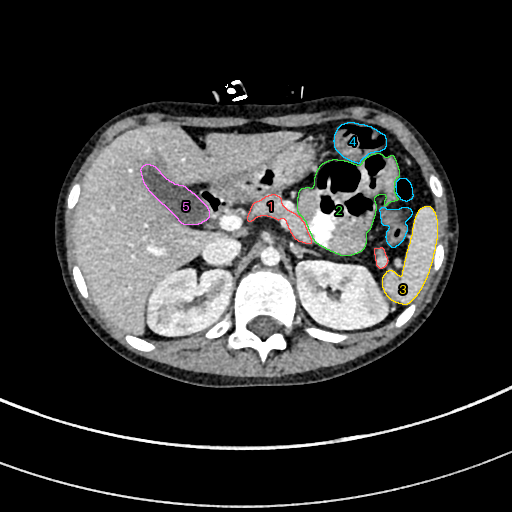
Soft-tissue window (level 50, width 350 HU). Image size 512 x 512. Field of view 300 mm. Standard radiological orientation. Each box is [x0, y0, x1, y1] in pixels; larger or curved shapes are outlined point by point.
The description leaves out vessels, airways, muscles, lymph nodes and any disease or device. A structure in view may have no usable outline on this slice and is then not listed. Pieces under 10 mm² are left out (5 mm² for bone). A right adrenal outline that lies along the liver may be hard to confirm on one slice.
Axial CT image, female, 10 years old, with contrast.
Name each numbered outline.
1: pancreas
2: small intestine
3: spleen
4: large intestine
5: gallbladder
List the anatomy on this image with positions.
Liver at outline 159,123 177,124 202,150 206,147 204,137 211,132 298,132 301,135 264,163 231,176 181,184 167,177 152,163 143,163 139,167 144,187 179,224 193,230 216,232 225,238 209,241 192,259 153,285 145,300 143,333 137,335 114,327 94,306 76,259 72,228 85,178 98,156 122,133; 71.3 cm². Gallbladder at outline 145,164 155,166 167,179 175,184 185,186 194,193 207,206 209,217 198,224 181,223 144,184 140,169; 6.9 cm². The right kidney is at outline 185,268 196,270 198,282 202,273 207,270 225,269 230,272 233,281 230,301 216,321 199,331 180,336 160,335 146,322 149,297 162,279; 16.1 cm². The duodenum is at outline 204,188 210,189 229,200 227,208 216,217 211,216 209,206 200,196 200,191; 1.7 cm². The stomach is at outline 297,141 310,144 314,149 315,158 308,173 287,187 270,192 248,203 235,202 211,188 210,184 220,178 232,178 262,166 287,145; 10.7 cm². The pancreas is at outline 271,194 279,196 281,198 282,204 288,210 295,213 301,218 311,238 311,243 305,243 295,239 290,232 286,221 283,218 278,220 270,216 261,215 251,221 247,220 247,216 252,204; [374, 247, 388, 268]; 5.1 cm². Spinal canal: outline 262,316 269,318 274,323 273,331 267,336 258,335 252,328 255,320. The left kidney is at outline 305,260 364,266 388,304 387,315 373,325 358,329 334,329 318,323 304,309 298,294 295,268 298,262; 17.6 cm². Small intestine: outline 375,153 394,156 399,169 399,176 394,182 398,199 384,205 385,195 377,195 374,198 375,215 366,233 364,248 351,255 340,255 312,238 306,222 297,211 298,192 301,188 313,186 316,171 322,163 337,159 359,165; 23.9 cm². The large intestine is at outline 347,122 371,126 384,134 386,138 385,148 380,151 369,153 359,163 343,157 335,149 333,140 337,128 341,124; outline 381,207 385,207 387,209 398,209 401,207 408,207 412,211 411,216 405,222 407,225 407,231 405,236 403,240 395,247 391,247 386,241 386,231 389,227 381,223 379,211; outline 399,178 406,178 411,184 413,196 411,199 407,201 400,199 396,193 396,181; 9.7 cm². The spleen is at outline 424,206 430,206 436,215 437,239 435,250 429,272 421,289 409,303 402,304 391,300 386,295 382,287 382,277 388,270 392,270 400,276 402,274 414,219 418,210; 9.7 cm². Bones: [68, 185, 80, 208]; [73, 267, 87, 297]; [126, 335, 154, 351]; [206, 320, 229, 338]; outline 261,271 281,275 289,283 295,301 293,317 289,326 264,313 254,316 245,324 245,328 262,342 275,333 282,336 285,347 283,349 272,348 264,360 253,347 234,348 229,344 230,336 236,331 237,289 244,278; outline 309,328 315,328 343,335 345,336 345,338 338,342 325,341 311,335 307,331; [396, 305, 414, 326]; [430, 176, 441, 196]; [434, 245, 443, 269]. Skin surface: outline 336,96 365,98 402,116 431,147 451,185 459,226 455,259 437,304 419,328 400,345 362,367 331,379 301,385 193,385 145,369 109,347 88,326 72,302 54,242 54,218 60,190 84,145 111,118 148,102 176,100 212,105 278,105.